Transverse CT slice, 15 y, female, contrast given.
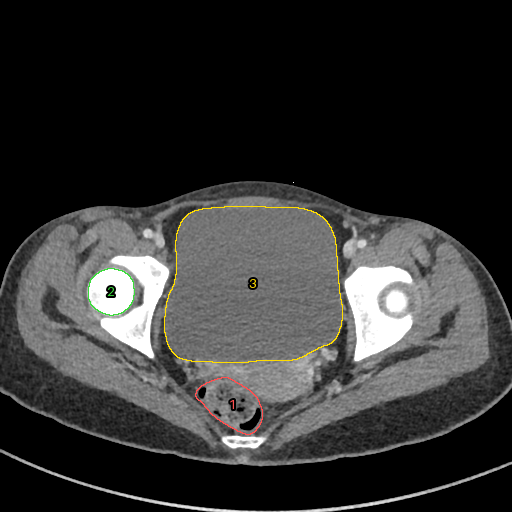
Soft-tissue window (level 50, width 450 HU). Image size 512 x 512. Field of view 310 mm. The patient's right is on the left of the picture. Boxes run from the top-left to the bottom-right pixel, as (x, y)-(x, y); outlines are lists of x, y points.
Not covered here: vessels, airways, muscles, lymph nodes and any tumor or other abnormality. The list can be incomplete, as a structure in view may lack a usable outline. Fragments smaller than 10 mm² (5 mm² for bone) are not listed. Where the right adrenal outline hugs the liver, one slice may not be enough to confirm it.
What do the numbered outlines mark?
1: rectum
2: right femoral head
3: urinary bladder
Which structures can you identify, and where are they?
The urinary bladder is at outline (224, 206) (298, 207) (316, 212) (327, 221) (335, 237) (342, 304) (341, 326) (331, 343) (292, 360) (191, 361) (179, 358) (171, 351) (164, 332) (164, 316) (176, 273) (178, 227) (182, 219) (194, 210). Rectum: outline (221, 377) (228, 377) (234, 380) (249, 389) (257, 397) (262, 409) (262, 419) (254, 432) (245, 434) (228, 426) (212, 415) (196, 398) (196, 390) (201, 385). The uterus and cervix are at outline (264, 361) (301, 362) (310, 376) (311, 385) (309, 389) (302, 395) (291, 399) (269, 402) (262, 399) (252, 389) (228, 375) (222, 369) (224, 364) (249, 364). Right femoral head at (88, 268)-(134, 315). Left femoral head: (385, 289)-(407, 314). Other bones: outline (120, 255) (147, 255) (168, 269) (168, 276) (150, 322) (149, 337) (153, 352) (152, 357) (114, 337) (100, 323) (100, 320) (105, 317) (119, 318) (124, 316) (144, 302) (144, 286) (136, 276) (126, 267) (111, 262) (114, 257); (222, 436)-(264, 448); outline (361, 266) (393, 266) (409, 274) (410, 283) (401, 281) (389, 283) (378, 294) (377, 303) (379, 309) (388, 316) (401, 318) (409, 314) (412, 323) (395, 343) (356, 361) (354, 359) (355, 322) (344, 282). Outer skin contour: outline (237, 181) (299, 186) (360, 210) (425, 222) (461, 243) (485, 267) (510, 307) (510, 393) (474, 420) (427, 441) (371, 455) (269, 468) (207, 463) (121, 445) (70, 428) (1, 394) (1, 273) (19, 246) (34, 231) (59, 216) (83, 208) (151, 205) (201, 188).